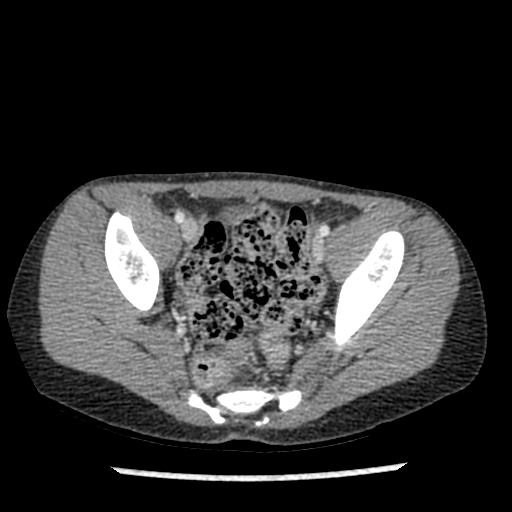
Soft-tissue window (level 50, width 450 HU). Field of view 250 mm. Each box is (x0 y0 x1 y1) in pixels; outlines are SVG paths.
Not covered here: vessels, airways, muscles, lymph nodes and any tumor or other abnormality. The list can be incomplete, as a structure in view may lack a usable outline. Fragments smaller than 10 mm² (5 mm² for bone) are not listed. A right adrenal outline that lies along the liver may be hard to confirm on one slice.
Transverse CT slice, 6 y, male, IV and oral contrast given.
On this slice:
| Organ or tissue | Where |
|---|---|
| Large intestine | outline M233 202L297 203L311 211L312 252L327 281L323 328L316 336L301 342L245 339L217 344H200L186 337L178 285L186 218L198 211Z |
| Rectum | outline M199 351L217 352L229 362V380L227 385L222 390L216 392H205L197 388L191 380L188 373V363L191 356Z |
| Skeleton | outline M116 212L130 218L134 233L155 260L158 268V290L153 303L147 310L138 309L125 297L107 267L105 237L110 218Z; outline M192 394L198 396L206 405L212 408H216L218 410L219 415L224 419V421L221 423H217L205 410L190 405L188 401Z; outline M242 390L264 391L273 396L264 402L257 409L249 412H235L221 404L218 400V397L222 394Z; (279 390 300 411); outline M388 231H396L403 240L402 263L396 278L363 324L348 339H341L335 330V316L341 287L369 254L379 237Z |
| Outer skin contour | outline M208 171L275 173L388 191L419 200L435 210L465 246L483 293L487 344L475 377L461 390L383 425L338 439L288 446L253 442L199 444L155 438L108 425L46 396L24 363L8 315L10 291L18 266L44 219L67 194L96 178L118 174Z |